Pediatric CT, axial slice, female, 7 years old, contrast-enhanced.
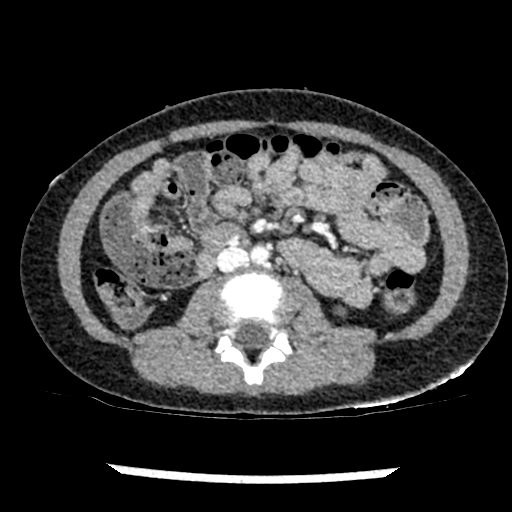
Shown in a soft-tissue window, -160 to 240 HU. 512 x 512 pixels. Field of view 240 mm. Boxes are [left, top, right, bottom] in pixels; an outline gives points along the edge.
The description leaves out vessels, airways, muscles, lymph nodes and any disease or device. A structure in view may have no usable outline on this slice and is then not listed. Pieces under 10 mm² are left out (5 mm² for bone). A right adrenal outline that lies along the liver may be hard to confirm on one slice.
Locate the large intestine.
At [93, 266, 148, 329]; outline 233,132 251,132 259,136 267,136 273,133 291,135 307,133 325,141 338,141 341,144 342,151 337,155 324,151 311,159 306,159 302,156 299,149 294,146 282,154 259,152 246,161 242,161 223,150 211,153 205,151 204,145 208,141 224,137; [381, 268, 415, 315].
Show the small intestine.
Outline 294,148 306,161 323,153 336,157 350,150 374,154 389,170 387,177 390,180 414,190 424,201 430,221 429,237 425,243 427,258 421,270 415,274 395,266 375,277 371,300 363,308 322,295 277,251 280,240 293,236 307,238 338,256 366,258 371,253 342,241 332,215 295,205 271,209 249,220 245,224 249,243 236,238 225,240 218,250 214,271 202,281 186,287 149,287 122,271 108,256 98,231 100,214 115,193 127,189 135,177 148,172 157,158 164,157 171,162 183,153 201,150 207,155 223,152 246,163 260,154 268,154 273,160 with a hole 176,202 184,210 187,226 197,235 196,241 168,220 166,212.
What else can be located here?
- Left kidney: [330, 303, 348, 319]
- Bones: outline 274,330 281,332 286,336 290,351 283,360 272,362 264,368 262,379 259,383 249,383 244,377 243,370 233,362 224,361 217,351 220,339 227,332 229,332 229,339 232,345 241,353 244,361 250,366 256,366 261,361 265,351 272,345 274,341 272,332; [222, 273, 281, 322]
- Skin surface: outline 253,88 312,90 371,108 429,141 479,191 495,218 510,256 510,294 490,339 459,375 421,395 377,407 307,415 215,415 151,407 102,392 74,375 44,343 24,301 20,256 30,218 52,181 109,136 163,108 209,94